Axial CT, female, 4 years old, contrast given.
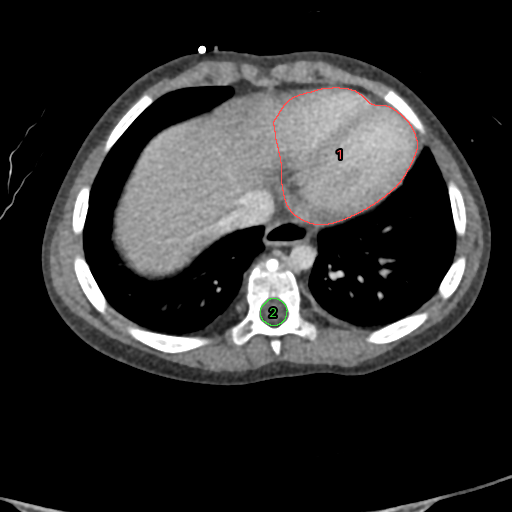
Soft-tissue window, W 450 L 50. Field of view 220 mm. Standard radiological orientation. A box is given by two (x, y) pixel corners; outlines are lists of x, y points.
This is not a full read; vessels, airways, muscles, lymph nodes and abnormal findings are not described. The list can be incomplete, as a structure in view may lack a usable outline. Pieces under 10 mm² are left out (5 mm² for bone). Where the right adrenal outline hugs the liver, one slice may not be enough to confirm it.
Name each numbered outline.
1: heart
2: spinal canal
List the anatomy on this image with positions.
Spinal canal: (260, 298)-(287, 325)
Right lung: outline (205, 86) (227, 86) (232, 93) (207, 111) (161, 129) (145, 144) (115, 203) (111, 245) (121, 265) (148, 281) (163, 281) (177, 276) (214, 243) (240, 230) (261, 228) (263, 248) (243, 272) (239, 289) (231, 302) (208, 324) (189, 332) (153, 329) (140, 325) (113, 307) (92, 274) (84, 251) (84, 225) (90, 192) (112, 147) (149, 106) (170, 92); 28.6 cm²
Left lung: outline (426, 149) (439, 171) (451, 211) (453, 254) (449, 266) (433, 292) (414, 309) (398, 317) (391, 319) (382, 315) (373, 320) (368, 313) (359, 322) (336, 315) (316, 298) (310, 287) (314, 265) (321, 257) (319, 236) (369, 218) (384, 207) (406, 184) with a hole (374, 219) (378, 219) (381, 225) (391, 221) (396, 226) (385, 236) (378, 236) (376, 229) (371, 230) (366, 225) with a hole (377, 255) (400, 258) (389, 266) (396, 270) (389, 280) (383, 280) (375, 272) with a hole (328, 261) (335, 268) (345, 269) (347, 275) (335, 283) (325, 282) (323, 276) with a hole (377, 288) (386, 293) (381, 310) (375, 301); 24.5 cm²
Heart: outline (332, 87) (355, 90) (372, 104) (396, 110) (411, 125) (417, 149) (401, 181) (384, 197) (345, 219) (313, 224) (294, 215) (286, 205) (273, 121) (292, 97); 27.5 cm²
Esophagus: (264, 220)-(311, 246); 1.9 cm²
Liver: outline (280, 89) (308, 89) (286, 99) (271, 121) (283, 200) (277, 203) (266, 187) (250, 189) (224, 213) (212, 239) (182, 270) (160, 279) (150, 279) (133, 271) (114, 246) (112, 228) (120, 196) (148, 142) (166, 128) (207, 114) (226, 100); 36.0 cm²
Bones: (72, 188)-(88, 232); outline (77, 258) (83, 260) (86, 264) (103, 296) (105, 306) (103, 311) (100, 311) (96, 308) (88, 299) (78, 281) (74, 266) (74, 263); outline (144, 96) (150, 98) (151, 101) (135, 117) (115, 141) (106, 149) (108, 139) (120, 120); outline (131, 329) (137, 329) (145, 332) (168, 336) (193, 338) (202, 340) (204, 343) (184, 351) (166, 352) (152, 347) (137, 339) (130, 332); outline (269, 259) (275, 259) (278, 262) (276, 270) (278, 272) (286, 269) (291, 271) (299, 296) (299, 318) (302, 324) (313, 327) (314, 336) (312, 338) (307, 334) (300, 335) (297, 333) (280, 335) (255, 333) (239, 345) (232, 338) (233, 329) (246, 318) (250, 309) (247, 298) (249, 278) (252, 271) (258, 266) (262, 271) (266, 271) (265, 263) with a hole (268, 297) (279, 297) (286, 304) (289, 312) (288, 318) (274, 329) (262, 322) (258, 315) (261, 304); outline (421, 314) (426, 315) (425, 319) (416, 328) (405, 335) (385, 343) (376, 343) (369, 340) (371, 335) (375, 332) (405, 318); outline (390, 91) (399, 97) (409, 107) (421, 124) (422, 130) (416, 127) (400, 111) (385, 99) (385, 96); outline (462, 258) (464, 260) (464, 269) (461, 278) (456, 288) (447, 297) (444, 297) (440, 291) (441, 283) (452, 265); (449, 185)-(466, 233)
Skin surface: outline (209, 50) (262, 55) (313, 50) (355, 58) (400, 80) (435, 115) (473, 173) (485, 203) (491, 234) (487, 269) (479, 292) (463, 318) (448, 333) (404, 359) (367, 373) (315, 373) (239, 385) (214, 385) (164, 377) (123, 363) (89, 345) (68, 326) (46, 288) (42, 271) (42, 242) (50, 211) (70, 165) (102, 115) (139, 78) (182, 56)